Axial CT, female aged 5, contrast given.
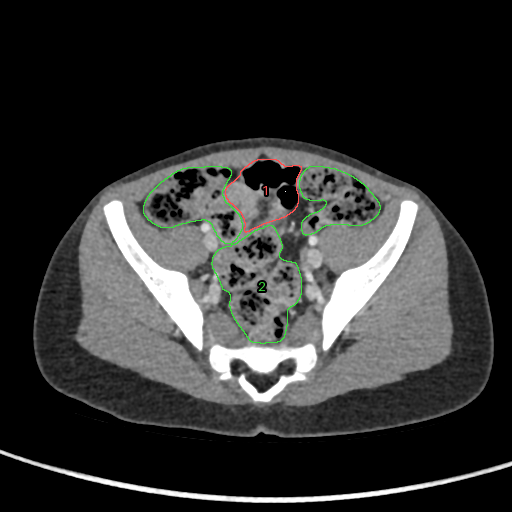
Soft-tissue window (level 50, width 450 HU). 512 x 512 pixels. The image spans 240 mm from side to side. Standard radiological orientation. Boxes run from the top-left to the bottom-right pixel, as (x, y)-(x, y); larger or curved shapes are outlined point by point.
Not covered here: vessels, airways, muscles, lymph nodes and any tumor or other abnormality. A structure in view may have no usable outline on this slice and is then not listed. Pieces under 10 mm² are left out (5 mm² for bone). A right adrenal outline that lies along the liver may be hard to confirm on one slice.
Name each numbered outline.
1: small intestine
2: large intestine
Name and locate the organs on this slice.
Small intestine: outline (257, 159) (276, 159) (285, 166) (301, 166) (296, 179) (298, 203) (295, 209) (286, 216) (245, 232) (244, 219) (226, 198) (225, 189) (245, 166)
Large intestine: outline (204, 166) (231, 170) (222, 194) (242, 222) (242, 229) (232, 243) (254, 230) (272, 225) (282, 244) (279, 256) (295, 262) (298, 267) (301, 294) (287, 310) (286, 330) (280, 341) (252, 342) (234, 319) (229, 306) (230, 295) (222, 289) (211, 264) (215, 252) (231, 244) (221, 241) (208, 221) (202, 219) (160, 227) (143, 213) (147, 196) (161, 181) (182, 168); outline (309, 166) (335, 168) (359, 180) (379, 202) (378, 214) (362, 225) (331, 224) (314, 233) (303, 234) (302, 220) (321, 209) (326, 203) (322, 199) (309, 200) (302, 196) (299, 180) (303, 171)
Bones: outline (114, 200) (121, 202) (126, 223) (147, 255) (159, 266) (178, 271) (186, 277) (189, 292) (202, 314) (201, 349) (187, 338) (118, 247) (104, 213) (104, 206); outline (307, 344) (311, 344) (315, 350) (314, 365) (303, 374) (304, 379) (287, 383) (268, 401) (254, 400) (241, 386) (239, 378) (242, 375) (258, 393) (264, 393) (274, 386) (282, 376) (289, 377) (295, 373) (297, 362) (294, 357) (287, 357) (281, 360) (267, 372) (255, 370) (243, 359) (233, 357) (228, 363) (230, 377) (226, 379) (220, 378) (222, 373) (217, 371) (210, 362) (210, 350) (215, 345) (232, 350) (251, 346) (279, 350) (283, 348) (301, 348); outline (405, 200) (415, 203) (417, 210) (408, 240) (400, 256) (369, 299) (344, 326) (330, 346) (324, 349) (322, 346) (323, 311) (331, 298) (336, 281) (346, 270) (356, 268) (368, 261) (385, 243) (397, 223) (401, 203)
Skin surface: outline (254, 137) (300, 140) (351, 156) (420, 190) (452, 224) (480, 271) (493, 328) (491, 370) (483, 388) (470, 402) (440, 417) (364, 433) (324, 437) (237, 437) (125, 421) (61, 393) (46, 380) (33, 346) (36, 303) (56, 247) (90, 200) (114, 181) (159, 160) (204, 144)